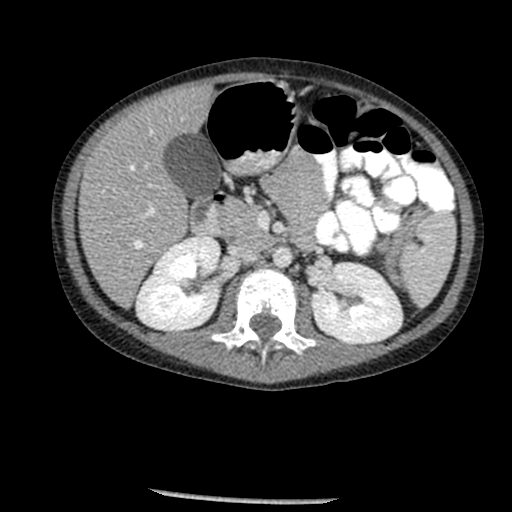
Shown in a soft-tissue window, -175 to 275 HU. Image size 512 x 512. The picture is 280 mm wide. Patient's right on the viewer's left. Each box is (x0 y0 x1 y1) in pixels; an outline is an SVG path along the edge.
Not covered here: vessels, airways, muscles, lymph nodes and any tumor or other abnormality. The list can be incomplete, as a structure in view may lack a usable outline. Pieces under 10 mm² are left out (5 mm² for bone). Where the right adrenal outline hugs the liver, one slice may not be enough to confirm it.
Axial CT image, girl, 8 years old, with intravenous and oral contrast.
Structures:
Liver: outline M208 79L212 81V90L200 127L192 133L172 136L163 149L165 169L185 197V233L160 252L139 282L132 305L124 307L100 285L82 245L78 196L86 160L104 134L138 105L172 88Z
Right kidney: outline M192 237H210L219 244L215 308L205 322L189 329L148 327L136 315L140 288L168 249Z
Gallbladder: outline M185 134H199L202 136L209 144L219 163V181L216 187L208 193L194 195L183 190L171 177L164 162V151L168 141L176 136Z
Duodenum: outline M220 189L227 190L230 193L229 201L222 213L206 228L197 231L191 229L189 218L192 208L198 202L211 196Z
Stomach: outline M257 80H274L287 85L299 100L300 112L290 143L281 158L265 171L237 176L230 173L220 159L208 137L206 123L212 102L219 92Z
Pancreas: (222 201 255 242)
Spinal canal: (250 314 281 337)
Small intestine: outline M334 93L366 98L404 120L440 158L455 196L453 209H431L423 201L409 203L397 225L362 255H346L325 248L311 251L298 246L281 212L262 187L261 179L283 160L297 130L315 115L321 100Z
Left kidney: outline M339 262L368 266L389 283L402 309L401 324L392 335L377 342L360 344L328 335L318 327L312 310V295L331 281L332 267Z
Large intestine: outline M415 204H422L428 212L418 221L409 235L400 258L401 285L399 287H395L392 285L389 279L386 257L391 242L402 223L405 211Z
Spleen: outline M442 212L451 213L455 220L453 255L437 291L424 307H420L415 304L405 285L401 273L402 260L414 246L413 235L421 222Z
Bones: outline M259 270L280 273L290 281L296 301L293 322L295 332L303 338L313 340L314 345L307 346L298 353L274 339L282 323L276 315L271 313L272 307L270 305L266 307L265 301L261 311L254 313L248 322L256 339H250L239 346L233 344L229 348L223 341L212 339L214 334H226L233 330L238 313L237 295L240 287L245 278Z
Skin surface: outline M247 57L316 62L366 78L426 116L463 160L475 185L483 219L479 274L471 300L456 326L422 358L351 381L280 391L247 389L176 374L126 357L91 333L70 305L54 259L51 211L58 173L74 142L106 109L148 84L193 67Z